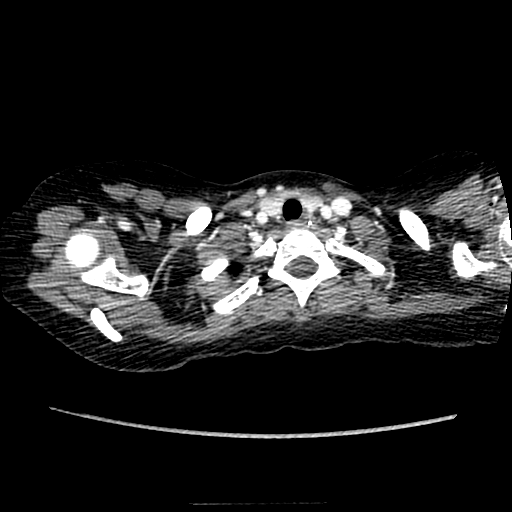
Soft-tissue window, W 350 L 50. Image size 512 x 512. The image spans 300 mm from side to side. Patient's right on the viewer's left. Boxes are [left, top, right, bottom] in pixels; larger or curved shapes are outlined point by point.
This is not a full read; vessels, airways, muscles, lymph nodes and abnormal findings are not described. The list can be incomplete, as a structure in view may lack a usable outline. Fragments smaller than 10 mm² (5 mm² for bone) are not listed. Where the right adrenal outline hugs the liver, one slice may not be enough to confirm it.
CT, axial slice, female, 12 years old, with intravenous and oral contrast.
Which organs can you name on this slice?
Spinal canal and esophagus.
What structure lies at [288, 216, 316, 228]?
Esophagus.
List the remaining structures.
- Spinal canal: [287, 257, 316, 277]
- Skeleton: [66, 234, 97, 266]; outline 109,258 113,259 116,269 120,273 128,277 144,277 147,281 148,290 142,295 137,295 93,285 85,282 82,279 82,275 84,273 101,265; outline 95,308 97,308 104,315 108,323 119,334 120,338 117,341 105,335 92,321 90,314 92,310; [186, 207, 211, 234]; outline 219,258 224,258 226,260 226,265 224,268 213,279 209,281 204,279 202,276 203,270; outline 252,278 255,278 257,280 257,288 246,300 227,313 221,313 217,311 215,306 221,299 235,291; outline 294,229 311,232 323,244 333,238 374,259 381,264 383,271 379,275 374,275 354,259 329,252 327,254 337,272 323,279 301,304 295,292 286,283 269,275 268,272 274,265 275,257 272,254 256,254 258,248 268,239 278,244 with a hole 298,255 306,255 318,265 317,271 304,280 294,278 283,270 283,267; outline 404,210 411,212 417,216 425,226 427,231 426,248 422,247 417,243 404,229 400,220 400,214; outline 456,244 464,244 477,260 485,263 490,263 493,265 487,269 480,270 473,275 460,275 455,267 453,260 453,250; [500, 220, 510, 244]
- Outer skin contour: outline 452,150 476,152 491,161 510,209 510,300 495,338 483,345 426,347 367,341 316,351 289,348 271,353 210,357 167,371 126,373 83,359 1,295 1,221 20,206 43,180 72,166 108,160 149,160 219,183 274,170 307,170 355,184 372,185 389,180 431,156